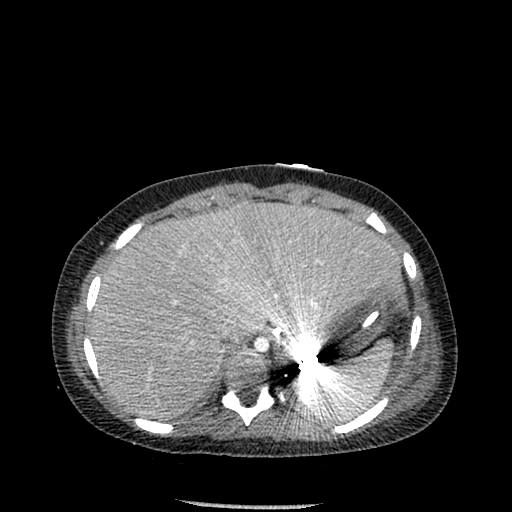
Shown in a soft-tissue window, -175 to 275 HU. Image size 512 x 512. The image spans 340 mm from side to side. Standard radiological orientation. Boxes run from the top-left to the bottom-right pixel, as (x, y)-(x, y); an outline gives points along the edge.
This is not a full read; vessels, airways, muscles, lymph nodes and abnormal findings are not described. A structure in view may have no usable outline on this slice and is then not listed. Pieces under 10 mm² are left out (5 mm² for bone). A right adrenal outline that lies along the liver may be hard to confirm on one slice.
Axial CT, 10 y, girl, contrast-enhanced.
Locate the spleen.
Outline (385, 338) (392, 341) (392, 356) (385, 381) (373, 401) (353, 417) (343, 421) (324, 421) (311, 412) (294, 392) (291, 384) (293, 373) (343, 362).
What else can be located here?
- Liver: outline (237, 202) (280, 202) (324, 208) (379, 236) (393, 248) (399, 261) (407, 308) (402, 309) (379, 291) (370, 291) (309, 331) (295, 331) (283, 321) (268, 319) (253, 333) (225, 347) (211, 381) (186, 412) (163, 420) (132, 413) (106, 389) (94, 352) (92, 319) (104, 274) (118, 254) (147, 228)
- Spinal canal: outline (242, 387) (255, 388) (259, 392) (257, 398) (249, 402) (242, 402) (237, 396) (238, 390)
- Stomach: outline (367, 296) (377, 296) (381, 299) (385, 306) (386, 320) (379, 335) (362, 350) (336, 361) (311, 366) (289, 366) (280, 363) (274, 357) (270, 342) (274, 325) (283, 324) (296, 334) (313, 332)
- Bones: outline (86, 339) (89, 340) (92, 346) (97, 366) (98, 377) (94, 374) (86, 359) (85, 352) (83, 349) (83, 344); outline (96, 277) (100, 279) (99, 289) (94, 305) (91, 309) (89, 309) (86, 304) (87, 295) (89, 287) (94, 278); outline (135, 224) (141, 225) (138, 231) (124, 245) (116, 248) (115, 244) (119, 237) (129, 227); outline (139, 418) (169, 424) (171, 426) (171, 430) (167, 433) (155, 433) (148, 431) (141, 428) (136, 423) (136, 420); outline (264, 388) (267, 389) (267, 392) (272, 398) (273, 402) (268, 408) (260, 411) (255, 415) (247, 425) (235, 410) (226, 407) (222, 402) (222, 398) (228, 392) (232, 391) (242, 406) (245, 408) (253, 407) (257, 403) (261, 391); outline (383, 399) (387, 401) (383, 409) (368, 422) (347, 432) (339, 433) (335, 430) (336, 426) (348, 423); (366, 213)-(385, 232); (403, 253)-(416, 277); outline (416, 317) (420, 319) (421, 327) (418, 340) (415, 346) (412, 347) (410, 342) (410, 335) (412, 324)
- Skin surface: outline (251, 164) (302, 164) (361, 180) (396, 202) (426, 238) (439, 264) (449, 298) (457, 339) (457, 368) (445, 406) (418, 433) (382, 447) (336, 455) (272, 459) (205, 453) (176, 455) (140, 447) (101, 431) (81, 415) (67, 396) (52, 351) (52, 309) (60, 274) (75, 244) (108, 211) (147, 186) (188, 174)